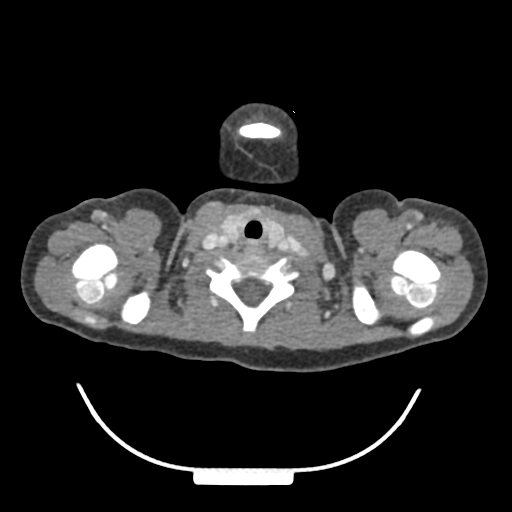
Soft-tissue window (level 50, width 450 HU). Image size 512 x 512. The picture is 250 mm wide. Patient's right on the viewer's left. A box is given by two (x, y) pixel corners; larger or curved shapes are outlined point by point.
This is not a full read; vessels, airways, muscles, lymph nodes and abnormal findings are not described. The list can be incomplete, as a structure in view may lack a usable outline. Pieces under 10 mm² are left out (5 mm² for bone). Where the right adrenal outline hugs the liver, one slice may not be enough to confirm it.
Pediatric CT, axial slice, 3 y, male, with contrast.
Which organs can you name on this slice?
Spinal canal and esophagus.
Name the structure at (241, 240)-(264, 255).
Esophagus.
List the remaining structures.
- Spinal canal: outline (248, 278) (255, 278) (262, 281) (269, 290) (266, 296) (258, 304) (254, 306) (250, 306) (242, 301) (234, 289) (238, 283)
- Skeleton: outline (98, 244) (110, 248) (116, 257) (116, 264) (111, 271) (115, 277) (115, 282) (111, 287) (107, 287) (97, 300) (88, 302) (83, 299) (78, 292) (78, 279) (74, 275) (72, 268) (77, 259) (87, 249); outline (141, 293) (146, 294) (149, 300) (149, 306) (145, 315) (136, 323) (126, 321) (122, 315) (124, 305) (131, 297); outline (224, 259) (234, 265) (239, 271) (239, 278) (233, 280) (230, 284) (240, 301) (250, 308) (257, 307) (268, 296) (273, 287) (269, 281) (262, 277) (269, 267) (280, 260) (284, 260) (281, 270) (286, 274) (295, 274) (289, 282) (293, 288) (292, 293) (276, 302) (257, 321) (254, 329) (251, 331) (244, 328) (240, 313) (227, 300) (210, 288) (211, 278) (208, 271) (220, 272) (222, 270) (220, 263); (241, 124)-(277, 137); outline (359, 287) (362, 287) (367, 291) (377, 311) (377, 317) (371, 323) (365, 323) (361, 321) (354, 310) (354, 292); outline (407, 251) (415, 251) (423, 254) (432, 261) (439, 272) (439, 277) (435, 281) (435, 294) (433, 299) (423, 307) (413, 305) (404, 295) (397, 293) (392, 287) (392, 280) (396, 275) (394, 262) (399, 255); (411, 318)-(432, 333)
- Outer skin contour: outline (219, 188) (275, 194) (327, 220) (332, 218) (340, 202) (364, 190) (380, 190) (450, 206) (469, 219) (481, 240) (487, 264) (483, 298) (469, 322) (446, 339) (348, 367) (307, 373) (262, 371) (222, 361) (185, 359) (100, 343) (47, 323) (29, 307) (20, 279) (22, 261) (32, 233) (47, 218) (87, 200) (139, 189) (153, 190) (168, 197) (183, 212) (198, 196); outline (251, 101) (278, 105) (295, 121) (299, 130) (302, 165) (301, 174) (295, 182) (282, 185) (250, 184) (226, 179) (217, 172) (218, 128) (233, 109)